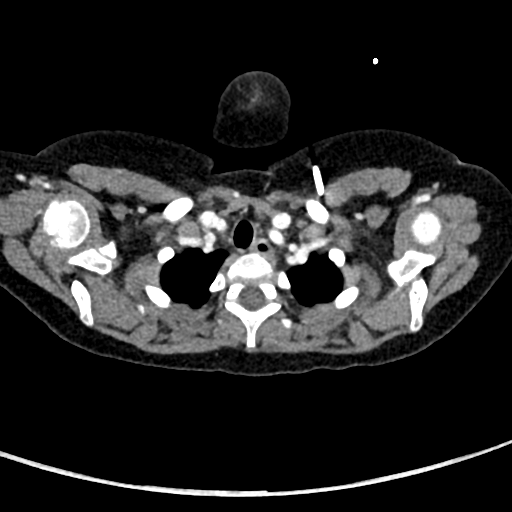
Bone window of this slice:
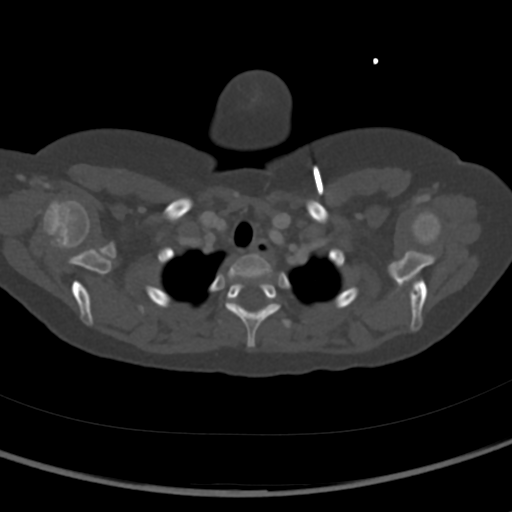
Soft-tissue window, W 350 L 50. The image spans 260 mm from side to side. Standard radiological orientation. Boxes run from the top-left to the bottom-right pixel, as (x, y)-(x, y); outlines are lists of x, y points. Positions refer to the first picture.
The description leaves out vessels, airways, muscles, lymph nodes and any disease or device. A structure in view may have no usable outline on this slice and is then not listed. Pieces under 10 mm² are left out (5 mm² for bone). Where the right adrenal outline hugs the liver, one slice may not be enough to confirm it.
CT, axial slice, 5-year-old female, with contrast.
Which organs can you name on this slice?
Spinal canal, right lung, left lung and esophagus.
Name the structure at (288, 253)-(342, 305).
Left lung.
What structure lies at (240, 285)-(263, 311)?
Spinal canal.
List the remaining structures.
Right lung: outline (187, 249) (198, 249) (204, 254) (218, 250) (222, 250) (225, 253) (225, 257) (207, 289) (209, 293) (207, 299) (196, 307) (186, 302) (174, 300) (165, 291) (161, 282) (161, 273) (165, 264); about 6.6 cm² on this slice
Esophagus: (251, 238)-(274, 258)
Skeleton: (44, 201)-(89, 247); outline (111, 242) (113, 243) (115, 249) (115, 257) (110, 269) (106, 273) (101, 274) (97, 271) (69, 262) (70, 258) (73, 256) (86, 250) (106, 246); outline (75, 280) (78, 281) (85, 288) (89, 295) (90, 312) (92, 317) (91, 325) (87, 325) (80, 318) (81, 313) (79, 306) (71, 292) (72, 283); (146, 286)-(169, 307); (158, 247)-(173, 262); (164, 198)-(192, 221); (210, 274)-(224, 291); outline (235, 283) (241, 284) (242, 287) (235, 299) (233, 300) (244, 309) (250, 312) (255, 312) (270, 303) (277, 303) (280, 306) (275, 312) (266, 317) (259, 324) (255, 330) (253, 346) (248, 346) (247, 344) (248, 330) (245, 324) (238, 316) (227, 309) (225, 306) (225, 303) (229, 300) (227, 297) (227, 293) (230, 286); (228, 254)-(271, 278); (260, 283)-(276, 299); (278, 272)-(289, 288); (306, 201)-(328, 223); (329, 248)-(344, 266); (335, 286)-(357, 308); outline (409, 250) (413, 250) (422, 254) (432, 255) (434, 257) (434, 260) (432, 263) (424, 266) (414, 277) (404, 282) (400, 286) (390, 274) (388, 267) (392, 262) (401, 259) (404, 256) (404, 254); (409, 279)-(427, 331); (412, 213)-(439, 243)
Outer skin contour: outline (252, 71) (275, 76) (288, 92) (289, 120) (280, 150) (350, 130) (391, 128) (427, 138) (464, 160) (485, 168) (510, 186) (510, 268) (452, 330) (418, 353) (382, 365) (267, 376) (174, 370) (103, 357) (72, 345) (1, 290) (1, 149) (31, 152) (79, 132) (131, 130) (203, 150) (225, 166) (258, 164) (271, 153) (231, 149) (221, 145) (214, 134) (216, 110) (223, 91) (233, 79)